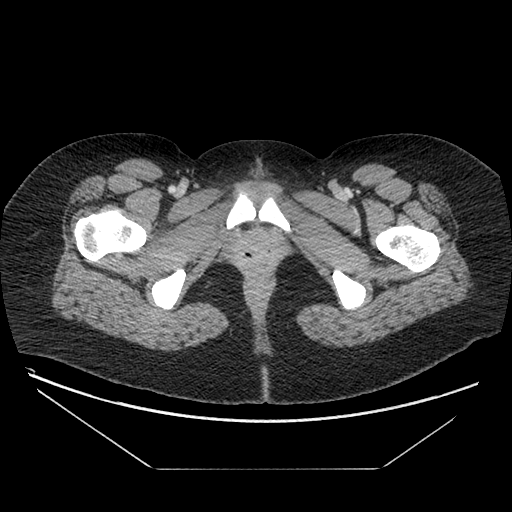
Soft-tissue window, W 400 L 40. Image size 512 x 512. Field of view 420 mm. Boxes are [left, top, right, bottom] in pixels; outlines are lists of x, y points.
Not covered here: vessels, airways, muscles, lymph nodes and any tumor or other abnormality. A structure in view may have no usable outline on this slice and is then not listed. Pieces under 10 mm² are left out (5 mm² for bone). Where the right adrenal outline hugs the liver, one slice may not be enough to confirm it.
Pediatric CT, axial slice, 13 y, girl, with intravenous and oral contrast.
Anatomy:
Right proximal femur: outline 111,210 141,227 145,232 145,242 132,250 108,251 96,260 88,259 78,249 75,237 76,224 79,220 90,215
Rectum: [243, 271, 269, 303]
Left proximal femur: [377, 226, 439, 272]
Other bones: [151, 269, 185, 309]; outline 240,194 244,194 252,203 255,209 255,216 252,219 242,221 228,228 226,225 227,218; outline 269,198 271,198 274,201 282,215 288,222 288,230 285,230 270,221 261,220 259,218 258,213 265,201; outline 337,269 350,279 362,285 365,289 364,300 355,308 348,309 341,302 332,277 334,271
Skin surface: outline 118,132 161,136 190,156 237,140 276,140 316,156 325,156 353,140 401,133 424,134 462,148 496,174 509,216 510,290 499,329 494,335 476,341 403,383 344,401 310,405 210,405 117,385 61,363 24,354 14,338 1,291 0,239 6,205 30,172 53,152 85,138